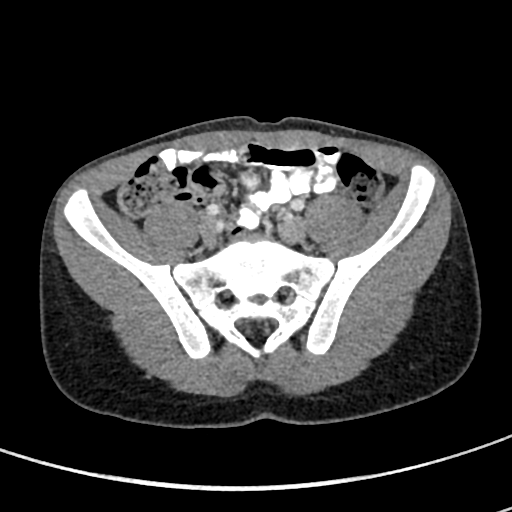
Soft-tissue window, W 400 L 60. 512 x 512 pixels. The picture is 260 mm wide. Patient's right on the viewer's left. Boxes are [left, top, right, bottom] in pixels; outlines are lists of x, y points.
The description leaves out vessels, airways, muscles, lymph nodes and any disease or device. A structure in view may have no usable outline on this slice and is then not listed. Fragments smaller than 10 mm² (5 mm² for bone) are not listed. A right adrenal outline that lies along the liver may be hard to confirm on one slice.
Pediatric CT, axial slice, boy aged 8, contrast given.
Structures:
Large bowel at outline 152,155 161,158 169,173 176,179 179,187 173,192 173,199 170,202 143,217 131,219 118,207 116,194 131,172 142,161; [336, 151, 384, 209]. The small bowel is at outline 250,141 286,148 335,144 340,149 334,165 337,184 328,193 299,194 285,203 274,203 264,213 256,231 232,242 226,234 225,223 248,191 239,181 239,173 245,170 256,172 260,185 267,188 271,171 262,165 211,160 208,163 226,183 225,191 211,201 192,205 175,200 180,183 159,151 165,148 213,151. The bone is at outline 80,189 86,191 98,219 120,247 150,265 167,264 172,278 178,264 200,262 236,242 263,240 305,256 326,258 333,265 333,273 321,287 306,321 270,352 264,347 279,327 274,317 249,315 238,317 233,322 235,329 259,352 256,357 210,325 175,279 175,285 204,327 209,343 209,351 203,357 193,358 181,343 169,316 147,287 127,268 84,239 69,222 64,208 with a hole 281,285 290,285 298,294 289,306 273,301 273,294 with a hole 227,289 240,302 229,310 218,309 213,303 214,293; outline 417,165 424,167 434,178 433,188 423,212 409,232 354,286 340,314 329,347 322,354 311,352 306,346 308,333 337,271 338,262 365,251 387,231 402,206 410,184 412,168. Body surface (skin): outline 228,116 260,120 302,117 347,126 410,144 440,166 463,210 481,298 477,349 466,371 453,384 418,403 352,421 322,425 258,421 218,429 175,429 117,419 79,406 57,387 47,369 41,346 38,279 42,229 58,188 78,168 104,154 182,126.